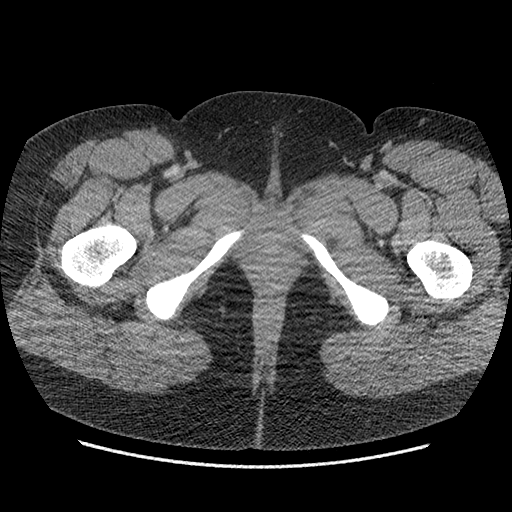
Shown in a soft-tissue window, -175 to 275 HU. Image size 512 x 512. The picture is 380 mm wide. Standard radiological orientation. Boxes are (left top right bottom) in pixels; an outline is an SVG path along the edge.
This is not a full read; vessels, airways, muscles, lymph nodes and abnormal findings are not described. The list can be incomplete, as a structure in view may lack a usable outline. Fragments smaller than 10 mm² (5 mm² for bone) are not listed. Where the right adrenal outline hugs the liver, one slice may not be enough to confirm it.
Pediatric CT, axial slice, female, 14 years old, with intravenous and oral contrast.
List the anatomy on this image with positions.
Right proximal femur: outline M114 225L121 227L134 237L135 253L121 264L113 273L110 281L103 285H83L71 279L61 267L62 252L66 242L84 232Z
Left proximal femur: outline M427 241L452 246L468 258L472 267V278L468 288L461 295L447 299L432 297L426 291L421 279L408 264L407 256L410 250L416 244Z
Other bones: outline M234 231L240 233L239 237L216 262L201 272L190 283L170 317L161 319L150 311L146 303V295L150 288L194 269L221 237Z; outline M305 234L312 236L323 245L337 268L345 277L386 300L390 309L387 311L383 320L371 325L358 319L343 287L319 262L315 252L303 238Z
Outer skin contour: outline M247 90L321 98L348 109L365 122H371L391 108H427L464 118L477 129L495 167L510 217V294L489 359L470 394L450 418L402 437L329 451H211L159 445L94 429L55 411L39 391L12 333L1 293L0 272L1 218L14 173L28 141L59 120L96 108L147 104L179 116L215 96Z